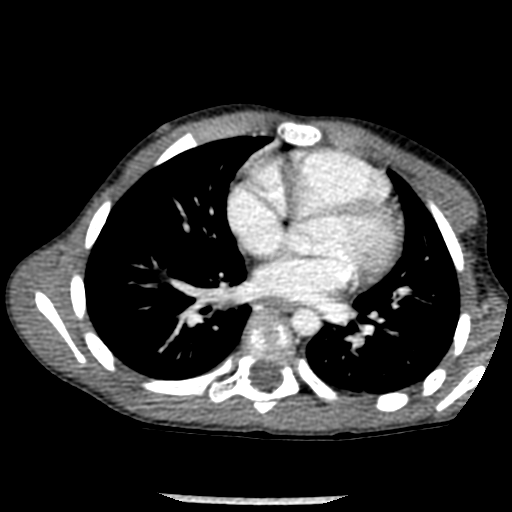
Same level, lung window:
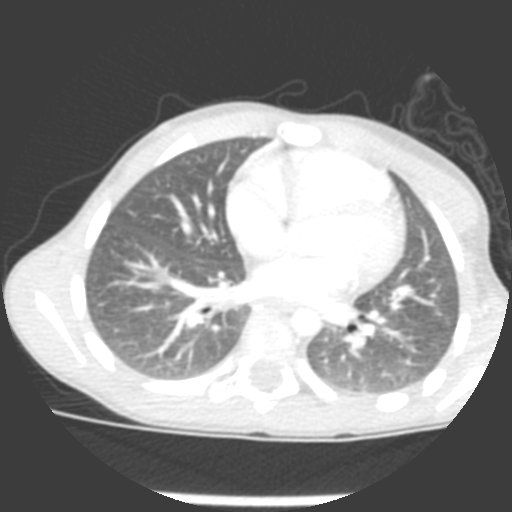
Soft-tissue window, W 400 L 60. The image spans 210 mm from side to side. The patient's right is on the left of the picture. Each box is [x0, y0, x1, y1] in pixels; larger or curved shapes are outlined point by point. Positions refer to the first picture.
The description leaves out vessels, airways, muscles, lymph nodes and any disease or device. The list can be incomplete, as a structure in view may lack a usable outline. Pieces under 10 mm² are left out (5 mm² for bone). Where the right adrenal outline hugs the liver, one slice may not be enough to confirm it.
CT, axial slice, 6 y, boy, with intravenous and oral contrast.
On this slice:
| Structure | Location |
|---|---|
| Right lung | outline 237,136 267,139 237,170 226,197 227,222 243,259 246,275 235,285 221,282 215,287 198,290 194,294 194,303 185,314 185,321 191,326 200,322 202,310 207,307 244,307 247,318 241,334 233,349 202,373 173,379 146,375 125,364 103,341 90,319 85,290 89,255 113,207 143,175 182,152; 47.4 cm² |
| Heart | outline 299,147 330,148 369,160 384,171 393,185 403,217 402,248 389,270 362,291 331,298 303,298 278,291 255,274 232,234 227,201 238,176 266,156; 36.2 cm² |
| Spinal canal | [249, 361, 281, 389] |
| Esophagus | [264, 297, 294, 311] |
| Left lung | [307, 332, 344, 373]; outline 403,191 411,192 418,199 441,236 455,274 458,308 450,342 435,365 417,379 390,383 373,380 357,363 368,339 376,334 390,339 399,335 370,304 370,295 404,254 407,221 401,198 with a hole 404,284 410,285 414,294 403,300 400,308 392,310 388,305 389,293; 19.8 cm² |
| Bones | outline 37,292 42,293 52,303 71,340 78,351 84,357 85,361 83,363 77,359 68,343 54,325 38,309 35,301; [70, 276, 85, 318]; [85, 202, 109, 247]; [85, 333, 113, 370]; outline 229,359 231,360 230,368 224,373 217,375 200,394 177,395 160,393 152,391 146,388 144,385 153,381 179,381 204,376 220,368; [156, 133, 196, 163]; outline 249,355 255,359 249,366 249,373 247,376 250,381 249,384 254,389 259,392 271,394 281,385 283,381 282,370 287,366 291,369 298,387 297,391 282,397 269,399 269,402 275,403 263,413 254,406 254,400 238,393 218,402 213,401 209,394 213,383 220,383 230,378 238,370 240,359; [250, 328, 265, 350]; [275, 325, 288, 346]; [277, 123, 320, 145]; [298, 359, 335, 399]; [377, 393, 407, 411]; [423, 369, 445, 395]; outline 431,203 440,211 445,218 459,244 463,259 463,267 460,270 457,268 452,258 444,237 434,217 430,207; outline 480,365 484,369 478,381 471,388 451,403 444,408 438,410 436,408 438,404 458,385 472,369; [454, 314, 470, 355] |
| Skin surface | outline 236,103 375,122 411,138 447,160 475,189 485,211 490,261 507,294 508,306 479,380 461,407 444,423 392,435 338,436 314,441 260,434 226,435 153,425 114,411 53,374 32,355 16,333 2,304 1,292 19,263 61,231 126,154 154,130 197,110 |